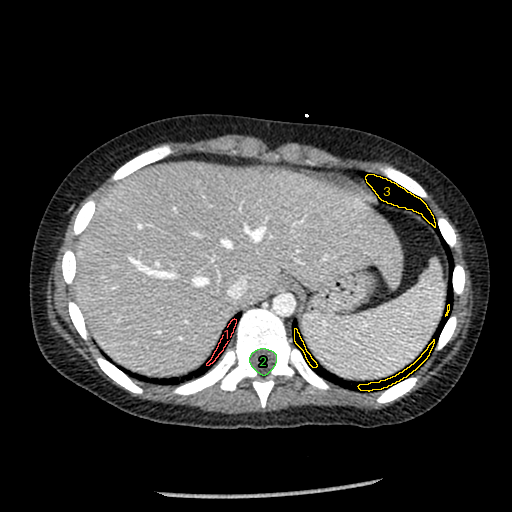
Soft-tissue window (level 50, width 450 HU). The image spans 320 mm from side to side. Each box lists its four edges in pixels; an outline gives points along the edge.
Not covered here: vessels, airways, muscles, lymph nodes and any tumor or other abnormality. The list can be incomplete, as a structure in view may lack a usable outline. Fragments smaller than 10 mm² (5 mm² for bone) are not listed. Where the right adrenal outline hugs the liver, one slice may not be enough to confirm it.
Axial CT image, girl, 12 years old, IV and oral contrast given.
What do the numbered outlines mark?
1: right lung
2: spinal canal
3: left lung
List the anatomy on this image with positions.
Spinal canal: left=249, top=348, right=276, bottom=375
Right lung: outline (234, 318) (236, 319) (236, 323) (229, 340) (215, 360) (209, 365) (206, 365) (206, 363) (211, 358) (216, 349) (228, 324)
Left lung: outline (294, 328) (297, 329) (306, 350) (316, 362) (316, 367) (312, 367) (309, 364) (303, 351) (295, 343); outline (433, 339) (434, 343) (427, 358) (406, 377) (381, 389) (373, 389) (368, 391) (360, 390) (358, 388) (357, 386) (359, 384) (378, 382) (380, 380) (384, 380) (401, 372) (412, 364) (421, 355); outline (367, 174) (374, 174) (386, 178) (420, 198) (426, 204) (433, 215) (435, 227) (429, 223) (420, 213) (411, 209) (406, 209) (404, 207) (398, 207) (396, 205) (381, 200) (366, 182) (365, 176); left=445, top=304, right=449, bottom=316
Esophagus: outline (283, 274) (295, 279) (297, 282) (296, 286) (292, 289) (272, 293) (278, 285)
Liver: outline (183, 161) (284, 168) (318, 178) (356, 196) (379, 212) (399, 238) (403, 272) (397, 289) (394, 291) (388, 285) (375, 265) (343, 272) (315, 289) (283, 273) (266, 297) (229, 317) (210, 353) (195, 369) (167, 377) (144, 375) (127, 369) (100, 347) (76, 302) (76, 250) (103, 195) (110, 188) (147, 166)
Spleen: outline (434, 255) (441, 265) (445, 300) (431, 336) (408, 364) (377, 379) (355, 380) (334, 373) (317, 359) (302, 332) (304, 312) (352, 315) (384, 304) (413, 287)
Stomach: left=305, top=267, right=378, bottom=313
Bones: left=61, top=251, right=75, bottom=283; outline (70, 302) (73, 302) (78, 307) (83, 317) (86, 330) (85, 338) (82, 337) (76, 329) (69, 315) (68, 307); outline (89, 201) (92, 201) (95, 204) (95, 209) (85, 228) (81, 232) (76, 234) (73, 228) (75, 218) (81, 208); outline (98, 358) (104, 359) (116, 367) (126, 375) (135, 385) (140, 388) (141, 392) (135, 393) (130, 391) (113, 380) (100, 367) (97, 361); outline (165, 146) (170, 151) (161, 158) (140, 167) (122, 178) (113, 178) (115, 173) (122, 166) (134, 158) (146, 152) (157, 148) (162, 148); outline (253, 309) (265, 309) (281, 321) (290, 350) (297, 350) (307, 366) (327, 387) (322, 389) (312, 385) (289, 359) (287, 365) (293, 373) (290, 376) (274, 375) (271, 371) (276, 364) (276, 356) (271, 350) (261, 347) (254, 350) (249, 357) (250, 365) (256, 374) (253, 377) (243, 377) (233, 390) (224, 390) (220, 387) (222, 377) (212, 385) (194, 393) (186, 395) (177, 393) (175, 390) (180, 386) (210, 372) (227, 352) (235, 352) (240, 321) (248, 310); outline (270, 380) (274, 383) (267, 396) (266, 403) (262, 407) (260, 398) (253, 386) (253, 382) (264, 382); outline (409, 378) (415, 378) (416, 381) (408, 391) (391, 401) (381, 403) (377, 400) (385, 391); outline (388, 168) (400, 172) (417, 183) (424, 191) (425, 196) (421, 196) (412, 192) (390, 178) (384, 171); outline (441, 218) (444, 219) (451, 226) (456, 235) (456, 242) (453, 245) (450, 245) (442, 235) (438, 225) (438, 221); outline (453, 316) (456, 319) (456, 326) (451, 337) (439, 349) (438, 343) (440, 335) (448, 320); left=452, top=266, right=465, bottom=293
Skin surface: outline (190, 114) (226, 114) (360, 130) (413, 152) (457, 188) (473, 211) (483, 236) (489, 264) (489, 294) (481, 331) (469, 361) (455, 384) (435, 405) (413, 419) (382, 427) (302, 425) (210, 429) (159, 423) (127, 413) (74, 383) (50, 364) (38, 346) (32, 326) (30, 264) (36, 234) (52, 196) (86, 156) (109, 140) (150, 122)